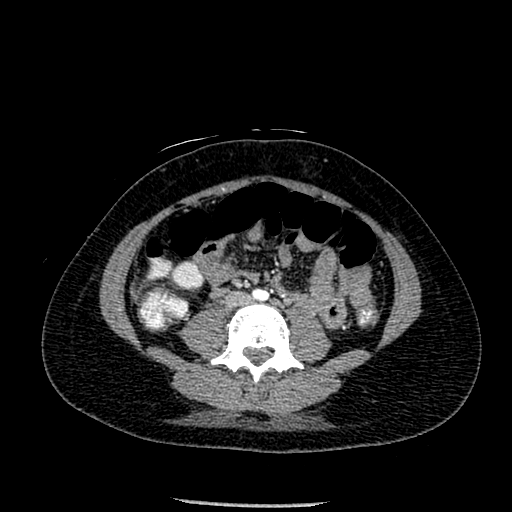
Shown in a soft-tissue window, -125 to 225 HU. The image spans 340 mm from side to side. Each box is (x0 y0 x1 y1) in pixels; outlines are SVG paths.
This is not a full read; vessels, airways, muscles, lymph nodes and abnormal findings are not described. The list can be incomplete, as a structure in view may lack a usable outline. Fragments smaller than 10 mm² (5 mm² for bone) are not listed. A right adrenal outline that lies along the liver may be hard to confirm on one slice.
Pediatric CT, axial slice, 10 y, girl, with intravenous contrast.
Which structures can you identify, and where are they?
Large bowel at outline M193 209L206 210L212 217L206 238L191 257L201 272L203 284L187 300L189 307L181 321L158 333H149L138 321L131 294L132 283L145 267L144 245L151 236L167 242L169 224Z; (354 301 377 328); area 29.5 cm². Small bowel: outline M262 180L274 181L342 206L363 219L375 232L378 246L370 262L372 277L369 284L372 299L358 305H350L347 299L346 318L339 327L326 328L314 312L269 285L280 266L277 238L252 243L243 236L239 237L231 259L238 269L259 273V282L254 284L244 277H236L223 284L229 290L227 293L214 297L210 294L206 276L194 257L213 229L216 203L226 194Z; area 70.0 cm². Bone at outline M259 304L273 308L282 317L288 330L289 350L302 367H289L281 371L269 367L255 381L253 374L246 366H240L234 371L224 363L214 364L211 361L226 350L228 325L235 314L246 306Z with a hole M267 345L276 351L271 358L257 367L242 353L246 346L259 348Z. Body surface (skin) at outline M284 137L307 138L326 144L376 171L410 202L443 246L469 293L481 337L479 370L461 407L434 429L404 441L319 453H255L147 441L105 425L68 404L52 386L44 368V318L64 270L113 204L151 169L197 146L220 140Z.